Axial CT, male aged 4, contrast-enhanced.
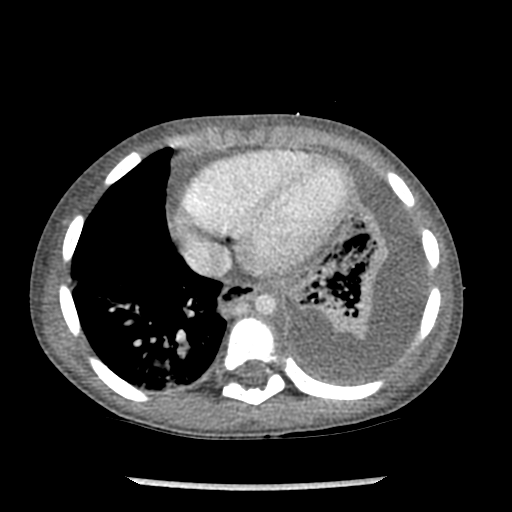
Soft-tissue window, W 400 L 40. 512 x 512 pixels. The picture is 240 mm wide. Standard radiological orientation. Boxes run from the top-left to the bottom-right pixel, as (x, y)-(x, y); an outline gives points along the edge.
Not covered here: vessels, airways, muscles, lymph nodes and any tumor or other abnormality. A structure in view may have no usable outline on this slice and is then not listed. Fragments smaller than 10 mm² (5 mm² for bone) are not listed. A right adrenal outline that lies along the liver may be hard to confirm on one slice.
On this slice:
Spinal canal at (236, 360)-(266, 383). Right lung at outline (164, 149) (171, 153) (162, 202) (169, 242) (192, 272) (220, 284) (213, 311) (224, 321) (225, 328) (213, 358) (194, 379) (186, 375) (179, 379) (172, 371) (171, 352) (183, 362) (192, 348) (186, 331) (179, 327) (171, 338) (165, 333) (160, 337) (161, 347) (168, 351) (167, 355) (164, 359) (155, 357) (145, 368) (146, 373) (154, 368) (154, 377) (148, 381) (137, 378) (132, 381) (114, 371) (96, 352) (86, 335) (74, 301) (74, 290) (80, 282) (72, 276) (72, 260) (86, 221) (108, 189) (149, 156) with a hole (106, 296) (116, 301) (124, 301) (128, 297) (137, 301) (143, 318) (124, 327) (121, 323) (134, 316) (126, 310) (110, 314) (107, 311) (109, 304) (104, 299) with a hole (189, 297) (198, 299) (193, 306) (196, 316) (189, 320) (181, 311) (182, 304) with a hole (136, 337) (145, 341) (139, 348) (131, 345). Heart: outline (270, 147) (309, 150) (333, 158) (342, 165) (350, 193) (346, 214) (338, 230) (311, 261) (274, 277) (228, 280) (195, 271) (182, 258) (171, 231) (172, 211) (186, 178) (196, 168) (218, 158). Esophagus at (218, 282)-(257, 307). The skeleton is at outline (62, 286) (68, 289) (76, 311) (79, 324) (79, 330) (76, 334) (74, 334) (70, 330) (62, 313) (60, 305) (60, 288); outline (78, 216) (82, 218) (81, 230) (70, 257) (68, 259) (65, 259) (63, 255) (63, 242) (70, 224); outline (91, 359) (99, 361) (119, 378) (140, 391) (146, 397) (146, 399) (142, 401) (136, 401) (124, 397) (113, 390) (98, 376) (91, 364); outline (133, 152) (139, 156) (139, 161) (119, 178) (110, 183) (106, 183) (106, 178) (110, 172) (123, 159); outline (275, 374) (277, 374) (282, 379) (284, 384) (283, 387) (279, 391) (258, 404) (251, 404) (243, 400) (226, 396) (223, 394) (224, 387) (231, 383) (238, 384) (245, 390) (255, 388) (264, 390) (269, 379); (225, 318)-(275, 369); outline (288, 358) (291, 358) (305, 374) (324, 383) (338, 386) (357, 386) (373, 382) (381, 383) (374, 392) (365, 397) (353, 400) (323, 398) (311, 395) (302, 391) (287, 374) (285, 368) (286, 360); (388, 173)-(413, 206); outline (434, 288) (438, 290) (440, 295) (438, 312) (431, 329) (425, 336) (421, 337) (421, 321) (423, 313) (430, 293); (422, 230)-(439, 267). The outer skin contour is at outline (226, 114) (300, 114) (352, 126) (395, 154) (437, 205) (459, 261) (463, 290) (461, 326) (444, 368) (424, 391) (403, 407) (361, 423) (278, 438) (184, 437) (142, 427) (114, 415) (69, 381) (42, 349) (30, 314) (30, 277) (42, 232) (65, 192) (97, 159) (142, 130) (181, 118).